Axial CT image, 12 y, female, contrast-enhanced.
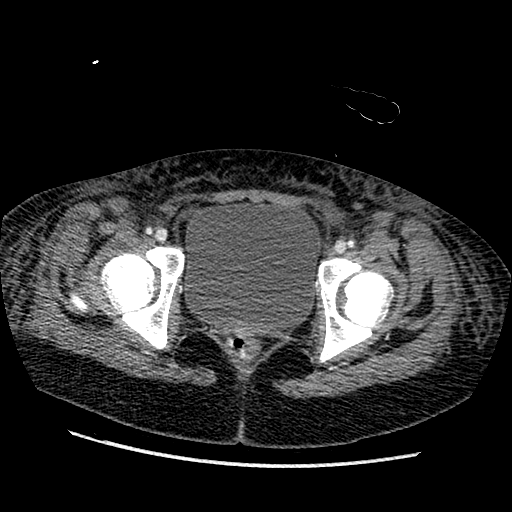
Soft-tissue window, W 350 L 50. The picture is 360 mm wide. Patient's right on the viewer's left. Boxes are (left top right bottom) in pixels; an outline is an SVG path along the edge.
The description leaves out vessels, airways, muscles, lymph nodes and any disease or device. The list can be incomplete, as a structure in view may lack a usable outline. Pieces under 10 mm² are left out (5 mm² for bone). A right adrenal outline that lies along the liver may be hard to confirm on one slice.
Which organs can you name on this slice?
Bladder, rectum, head of the right femur and head of the left femur.
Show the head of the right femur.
At (71 293 88 308); (100 252 153 311).
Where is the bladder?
Outline M221 205L293 207L303 211L314 222L319 237L313 280L314 299L309 312L295 326L282 331L241 333L204 323L191 311L185 296L188 224L198 210Z.
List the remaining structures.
- Rectum: (225 333 264 367)
- Head of the left femur: (345 272 393 326)
- Remaining bones: outline M155 247L175 248L184 256L183 268L176 280L171 297L167 315V340L162 348L152 345L125 324L122 319L126 312L146 305L151 306L157 301L160 293L161 270L145 256L148 250Z; outline M336 258H343L360 266L357 273H352L338 284L335 298L336 311L348 321L351 320L357 324L367 326L371 330V335L322 361L320 356L326 332L318 271L324 261Z
- Body surface (skin): outline M220 148L294 152L360 170L440 207L489 244L510 271V295L487 363L462 402L428 421L388 435L336 447L280 450L195 443L145 433L61 401L36 385L16 344L1 296L3 217L30 196L56 186L119 172L169 156Z